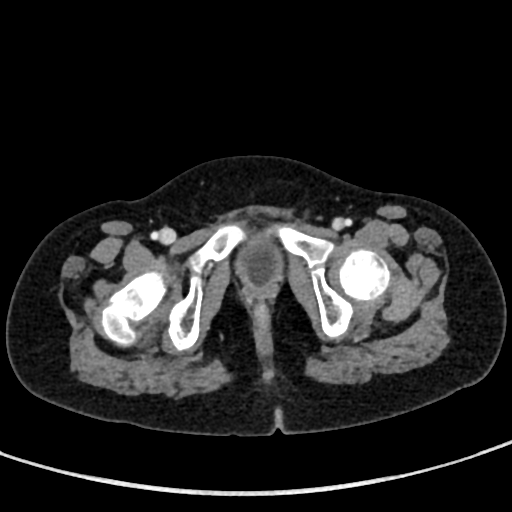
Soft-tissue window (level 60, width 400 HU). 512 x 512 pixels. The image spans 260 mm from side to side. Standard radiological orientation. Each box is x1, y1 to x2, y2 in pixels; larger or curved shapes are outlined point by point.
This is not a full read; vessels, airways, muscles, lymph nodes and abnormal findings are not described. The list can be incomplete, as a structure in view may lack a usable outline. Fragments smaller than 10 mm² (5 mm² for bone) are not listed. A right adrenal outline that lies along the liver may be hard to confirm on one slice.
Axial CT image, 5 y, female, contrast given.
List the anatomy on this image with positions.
[{"structure": "upper right femur", "location": ["outline [149, 272, 156, 272, 161, 276, 165, 285, 164, 293, 157, 304, 141, 319, 128, 318, 126, 320, 127, 325, 135, 334, 135, 341, 131, 345, 119, 343, 106, 333, 102, 321, 102, 312, 109, 304, 111, 296, 122, 290, 136, 278]"]},
{"structure": "bladder", "location": ["x1=237 y1=237 x2=282 y2=290"]},
{"structure": "upper left femur", "location": ["x1=338 y1=250 x2=389 y2=299"]},
{"structure": "remaining bones", "location": ["x1=168 y1=276 x2=202 y2=349", "outline [227, 226, 237, 227, 243, 234, 241, 239, 220, 260, 209, 258, 203, 263, 199, 271, 196, 271, 192, 268, 189, 264, 190, 257, 202, 248, 219, 229]", "outline [285, 227, 291, 228, 313, 238, 324, 240, 332, 244, 333, 247, 327, 254, 324, 261, 321, 263, 314, 264, 310, 267, 307, 260, 303, 256, 292, 253, 284, 245, 279, 234, 279, 230]", "outline [321, 267, 323, 268, 323, 277, 326, 284, 349, 303, 352, 309, 346, 329, 337, 336, 329, 336, 322, 329, 319, 305, 312, 279, 312, 272]"]},
{"structure": "body surface (skin)", "location": ["outline [244, 155, 298, 160, 360, 186, 428, 200, 455, 215, 488, 255, 509, 310, 503, 345, 490, 371, 465, 389, 388, 420, 325, 433, 257, 438, 202, 437, 98, 423, 66, 413, 28, 391, 8, 359, 3, 328, 16, 282, 41, 240, 54, 227, 83, 210, 147, 194, 203, 162]"]}]